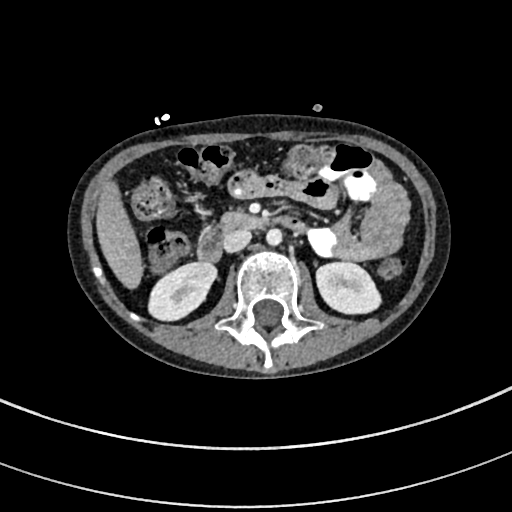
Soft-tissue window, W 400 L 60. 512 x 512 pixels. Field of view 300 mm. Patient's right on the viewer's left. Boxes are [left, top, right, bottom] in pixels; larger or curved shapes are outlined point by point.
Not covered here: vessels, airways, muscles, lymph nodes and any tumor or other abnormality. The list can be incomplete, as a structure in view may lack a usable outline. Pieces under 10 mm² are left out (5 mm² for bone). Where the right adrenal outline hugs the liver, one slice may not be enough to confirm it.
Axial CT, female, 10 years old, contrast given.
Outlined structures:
- Vertebral canal: [255, 301, 281, 323]
- Liver: outline 108,180 113,181 117,186 123,208 139,246 141,280 134,289 128,288 119,280 100,247 96,225 97,208 101,190
- Pancreas: [221, 212, 269, 235]
- Duodenum: [197, 223, 222, 263]; outline 282,215 289,215 302,221 306,225 304,232 301,234 280,223 275,225 271,224 271,220 273,218
- Small bowel: outline 337,142 356,144 371,151 388,166 393,179 404,187 411,202 410,219 403,235 403,245 396,252 355,262 323,258 314,251 306,230 329,226 345,214 349,207 345,189 331,210 316,209 287,196 236,199 227,192 230,176 244,168 250,168 260,176 273,174 285,180 309,180 323,165 332,162
- Large bowel: [131, 176, 177, 221]; [145, 225, 191, 274]; [176, 144, 233, 185]; [280, 144, 334, 179]; [377, 257, 407, 281]
- Right kidney: outline 195,262 212,264 217,271 203,301 188,314 173,321 163,321 154,317 148,309 148,301 154,285 161,278 181,266
- Left kidney: outline 329,262 350,262 363,268 371,277 379,293 381,300 379,306 373,311 362,314 346,314 330,307 320,294 315,277 318,268
- Bone: [95, 268, 100, 275]; [131, 314, 138, 319]; outline 262,252 278,254 293,264 297,274 296,303 299,312 318,324 316,329 306,332 296,341 274,346 273,340 285,331 282,324 283,306 269,297 258,300 252,307 253,328 267,346 271,359 271,365 268,367 265,365 266,353 262,349 254,344 241,343 227,330 219,330 216,327 236,310 238,275 243,264 250,257
- Body surface (skin): outline 242,114 299,114 356,122 404,144 435,175 447,203 451,225 451,244 445,269 419,314 392,341 370,355 326,371 277,379 234,379 186,371 131,345 110,326 82,290 70,259 66,225 72,195 90,165 109,148 136,134